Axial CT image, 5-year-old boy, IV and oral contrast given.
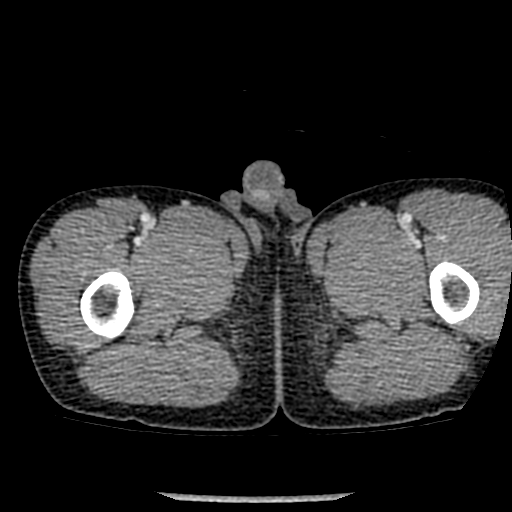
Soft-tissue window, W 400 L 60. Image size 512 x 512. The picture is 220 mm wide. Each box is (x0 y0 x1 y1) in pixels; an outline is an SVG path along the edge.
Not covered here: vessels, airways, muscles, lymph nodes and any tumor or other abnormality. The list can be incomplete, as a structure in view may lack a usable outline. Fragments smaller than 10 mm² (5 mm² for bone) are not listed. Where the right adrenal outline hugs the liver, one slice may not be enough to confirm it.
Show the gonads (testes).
At (221 191 242 209); outline M285 189H288L293 193L295 201L299 206L306 208L310 211V214L306 219L301 221H292L280 212L277 207V203L280 195Z.
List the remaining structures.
Bones: outline M108 271H117L126 278L131 290L133 304V313L126 326L119 334L113 337H107L91 330L84 321L80 309V301L86 289L94 280Z; (429 261 479 323)
Skin surface: outline M260 162L275 166L295 193L312 206L325 205L377 184L410 178H470L486 182L499 191L510 207V305L479 379L459 406L426 419L369 429L324 430L275 420L243 431L198 432L91 417L65 408L50 395L32 362L18 305V269L22 249L42 213L66 196L106 186L155 185L217 194L231 188L251 166Z